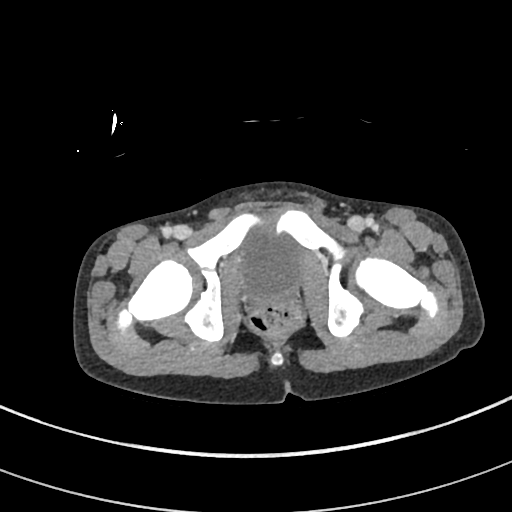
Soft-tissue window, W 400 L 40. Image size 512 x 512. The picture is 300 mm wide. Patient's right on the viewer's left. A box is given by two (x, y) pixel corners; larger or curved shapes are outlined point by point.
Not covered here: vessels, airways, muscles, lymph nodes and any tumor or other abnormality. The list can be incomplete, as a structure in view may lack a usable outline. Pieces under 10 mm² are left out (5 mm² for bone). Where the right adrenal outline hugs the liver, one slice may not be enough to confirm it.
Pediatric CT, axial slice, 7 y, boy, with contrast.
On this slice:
Upper right femur at outline (164, 261) (172, 261) (182, 265) (191, 277) (192, 290) (187, 304) (177, 312) (164, 317) (138, 319) (133, 315) (131, 322) (126, 327) (118, 328) (118, 314) (128, 308) (130, 300) (152, 269). Bladder at outline (258, 225) (268, 225) (278, 234) (284, 232) (288, 234) (301, 253) (299, 285) (291, 293) (276, 299) (255, 299) (245, 291) (242, 283) (241, 249) (249, 231). Rectum: (248, 300)-(302, 340). Upper left femur: outline (368, 257) (391, 262) (422, 283) (435, 296) (437, 303) (435, 315) (430, 317) (419, 301) (415, 305) (408, 307) (390, 307) (362, 289) (356, 282) (355, 272) (360, 262). The remaining bones are at outline (244, 214) (252, 215) (258, 220) (248, 228) (237, 247) (217, 259) (212, 270) (216, 273) (220, 283) (223, 334) (218, 340) (211, 342) (197, 336) (185, 321) (186, 314) (198, 302) (201, 293) (207, 289) (207, 280) (202, 270) (208, 269) (201, 267) (188, 253) (188, 249) (200, 246) (217, 235) (232, 220); (272, 355)-(282, 364); outline (289, 210) (300, 211) (306, 214) (341, 249) (343, 253) (341, 257) (337, 259) (334, 254) (325, 246) (320, 246) (316, 249) (310, 249) (302, 245) (287, 231) (282, 230) (279, 232) (277, 230) (278, 222) (281, 216); outline (335, 264) (340, 265) (338, 274) (340, 285) (360, 302) (363, 309) (359, 316) (357, 325) (346, 336) (341, 337) (335, 336) (328, 327) (328, 284) (332, 268). Body surface (skin): outline (272, 181) (296, 182) (352, 198) (416, 206) (444, 218) (463, 244) (481, 302) (483, 329) (477, 341) (448, 362) (425, 373) (387, 387) (332, 399) (290, 398) (260, 405) (192, 403) (139, 395) (89, 376) (76, 357) (72, 317) (78, 271) (91, 245) (106, 232) (123, 224) (184, 208) (230, 188).